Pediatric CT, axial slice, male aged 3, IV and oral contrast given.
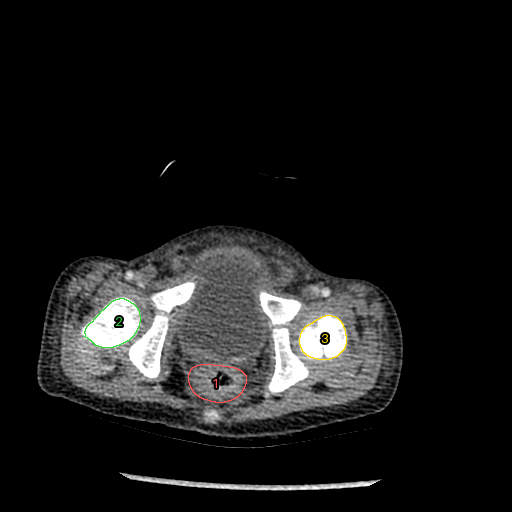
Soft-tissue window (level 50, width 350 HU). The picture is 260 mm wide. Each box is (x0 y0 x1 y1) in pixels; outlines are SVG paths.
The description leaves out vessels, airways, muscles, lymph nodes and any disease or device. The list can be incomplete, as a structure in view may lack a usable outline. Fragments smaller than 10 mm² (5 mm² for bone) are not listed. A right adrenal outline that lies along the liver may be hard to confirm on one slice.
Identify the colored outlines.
1: rectum
2: upper right femur
3: head of the left femur
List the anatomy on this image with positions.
Upper right femur: outline M119 298L130 301L139 310L140 322L136 332L129 340L113 347L95 345L84 336L86 326L111 301Z; area 5.1 cm²
Bladder: outline M224 271L247 275L256 293L263 341L256 354L245 362L200 359L188 350L183 341L184 315L197 288L206 278Z; area 15.6 cm²
Rectum: outline M200 364L229 366L241 370L246 375V383L242 392L237 397L224 402H215L199 397L193 392L189 385L188 374L192 367Z; area 4.8 cm²
Head of the left femur: outline M325 315L335 316L341 321L345 329L346 344L344 349L337 356L329 359H317L306 355L302 351L299 344V337L302 329L306 325Z; area 4.4 cm²
Remaining bones: outline M158 315L167 318V329L160 352L159 372L155 377H148L144 375L130 359L129 349L151 328L156 316Z; outline M187 282H191L193 284V288L190 296L183 303L174 305L168 312L157 307L156 303L152 298L153 296Z; outline M262 293H266L287 300H294L300 305L299 309L291 319L284 323L274 324L272 323L271 318L263 310L261 305L260 296Z; outline M282 328L287 329L289 348L291 353L293 357L307 370V375L281 391H271L268 387L274 375L276 363L274 330Z
Body surface (skin): outline M212 225L241 226L275 236L320 269L369 282L387 296L397 314L403 352L397 387L381 410L349 423L295 437L224 441L107 415L58 398L42 387L38 378V356L43 322L52 288L66 267L89 256L134 257L181 234Z